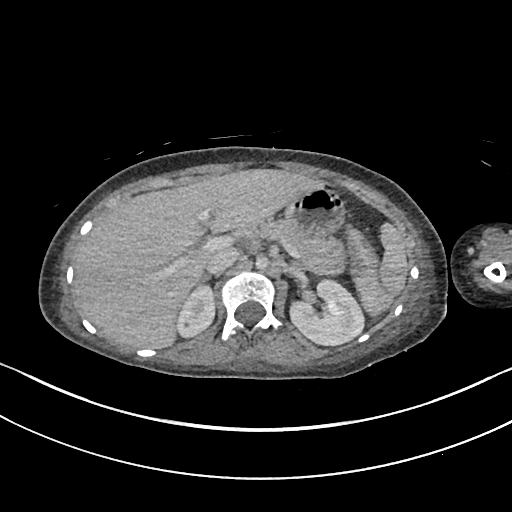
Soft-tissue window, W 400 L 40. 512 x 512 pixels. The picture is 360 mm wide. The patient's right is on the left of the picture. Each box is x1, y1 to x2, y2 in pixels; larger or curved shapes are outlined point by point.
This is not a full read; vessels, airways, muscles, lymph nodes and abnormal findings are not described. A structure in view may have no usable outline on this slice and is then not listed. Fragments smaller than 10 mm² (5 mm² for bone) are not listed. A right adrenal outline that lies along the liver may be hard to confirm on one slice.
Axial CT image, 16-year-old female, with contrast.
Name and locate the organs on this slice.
[{"structure": "spinal canal", "location": ["x1=234 y1=301 x2=265 y2=324"]},
{"structure": "liver", "location": ["outline [253, 169, 298, 174, 324, 185, 273, 213, 245, 235, 212, 231, 198, 238, 197, 244, 202, 250, 215, 252, 177, 311, 173, 344, 138, 349, 106, 339, 83, 313, 74, 290, 73, 258, 88, 232, 107, 214, 132, 198]"]},
{"structure": "spleen", "location": ["x1=380 y1=222 x2=406 y2=294"]},
{"structure": "stomach", "location": ["x1=285 y1=189 x2=345 y2=234"]},
{"structure": "pancreas", "location": ["outline [277, 221, 286, 222, 307, 234, 325, 237, 337, 242, 346, 253, 347, 261, 344, 270, 332, 275, 315, 273, 304, 264, 298, 252, 290, 244, 257, 233, 256, 230, 259, 226]"]},
{"structure": "small intestine", "location": ["x1=349 y1=257 x2=354 y2=274", "x1=368 y1=222 x2=378 y2=236"]},
{"structure": "large intestine", "location": ["outline [347, 225, 354, 226, 372, 245, 378, 261, 379, 284, 393, 297, 388, 310, 376, 318, 371, 318, 365, 313, 354, 285, 355, 260, 345, 240, 345, 228]"]},
{"structure": "right adrenal gland", "location": ["x1=196 y1=277 x2=203 y2=286"]},
{"structure": "right kidney", "location": ["x1=177 y1=284 x2=214 y2=338"]},
{"structure": "left kidney", "location": ["outline [323, 279, 332, 280, 346, 289, 355, 299, 363, 314, 361, 332, 346, 343, 338, 345, 315, 343, 307, 338, 290, 319, 290, 306, 297, 301, 309, 304, 319, 318, 327, 316, 328, 305, 317, 295, 318, 284]"]},
{"structure": "skeleton", "location": ["x1=67 y1=267 x2=72 y2=282", "x1=81 y1=222 x2=91 y2=234", "x1=83 y1=320 x2=95 y2=332", "x1=138 y1=349 x2=154 y2=356", "outline [243, 272, 260, 274, 271, 283, 274, 291, 271, 311, 272, 315, 280, 324, 275, 327, 271, 323, 266, 328, 258, 326, 257, 324, 266, 315, 266, 309, 259, 301, 252, 299, 246, 300, 240, 303, 233, 313, 234, 319, 241, 324, 241, 326, 237, 325, 233, 327, 232, 330, 234, 332, 230, 333, 226, 339, 223, 339, 222, 333, 226, 323, 227, 310, 224, 304, 222, 290, 228, 281]", "x1=359 y1=335 x2=367 y2=341", "x1=395 y1=305 x2=401 y2=314", "x1=411 y1=267 x2=417 y2=277", "x1=484 y1=261 x2=506 y2=282"]},
{"structure": "outer skin contour", "location": ["outline [226, 145, 329, 154, 377, 172, 402, 188, 430, 221, 444, 250, 448, 267, 447, 308, 439, 324, 409, 349, 357, 373, 334, 379, 165, 375, 121, 363, 60, 334, 42, 312, 38, 287, 48, 247, 70, 213, 108, 178, 141, 160]", "outline [489, 222, 511, 225, 511, 305, 506, 308, 483, 308, 465, 300, 455, 287, 451, 271, 451, 256, 457, 240, 471, 228]"]}]